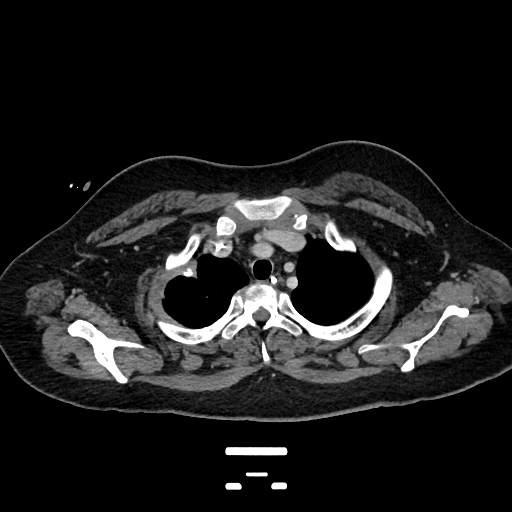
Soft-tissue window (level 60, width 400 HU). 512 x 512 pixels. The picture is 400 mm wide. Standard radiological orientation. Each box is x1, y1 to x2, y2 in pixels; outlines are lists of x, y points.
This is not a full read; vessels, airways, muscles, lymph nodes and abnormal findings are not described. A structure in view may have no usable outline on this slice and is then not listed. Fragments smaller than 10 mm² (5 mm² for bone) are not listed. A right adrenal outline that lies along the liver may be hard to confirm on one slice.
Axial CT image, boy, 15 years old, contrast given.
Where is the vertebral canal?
At x1=254 y1=308 x2=269 y2=324.
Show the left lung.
Outline [311, 240, 321, 240, 336, 252, 358, 255, 371, 272, 371, 288, 365, 300, 347, 316, 334, 323, 315, 323, 305, 317, 292, 302, 292, 293, 298, 286, 298, 261].
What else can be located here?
Right lung: outline [208, 255, 232, 260, 245, 273, 247, 282, 231, 294, 227, 308, 214, 321, 201, 327, 192, 327, 174, 318, 164, 307, 166, 287, 179, 277, 196, 280, 198, 261]
Esophagus: x1=268 y1=273 x2=280 y2=286
Bone: outline [77, 320, 89, 322, 97, 330, 110, 339, 132, 342, 142, 346, 129, 347, 118, 345, 113, 349, 112, 354, 114, 362, 122, 375, 127, 379, 125, 382, 122, 383, 118, 381, 111, 372, 96, 359, 93, 346, 85, 338, 80, 336, 73, 336, 69, 333, 68, 327]; outline [385, 269, 391, 275, 391, 284, 383, 304, 363, 328, 341, 339, 331, 340, 313, 336, 304, 326, 285, 313, 293, 312, 285, 301, 281, 308, 277, 308, 277, 312, 301, 329, 298, 334, 274, 325, 264, 328, 270, 313, 262, 305, 252, 313, 255, 324, 247, 323, 229, 338, 223, 337, 222, 332, 237, 317, 236, 315, 210, 339, 193, 344, 173, 339, 159, 324, 163, 322, 189, 330, 208, 327, 225, 314, 234, 296, 239, 296, 243, 302, 251, 300, 263, 292, 258, 286, 265, 285, 274, 290, 277, 301, 280, 294, 286, 294, 293, 308, 312, 324, 322, 327, 335, 326, 358, 312, 372, 298, 376, 282] with a hole [235, 300, 244, 309, 240, 316, 237, 312, 230, 314]; outline [195, 235, 198, 237, 198, 243, 197, 247, 189, 259, 182, 264, 168, 269, 166, 267, 166, 261, 168, 257, 171, 255, 177, 256, 180, 254, 185, 249, 190, 238]; x1=216 y1=217 x2=235 y2=235; x1=235 y1=196 x2=290 y2=219; x1=247 y1=286 x2=256 y2=295; x1=262 y1=344 x2=269 y2=361; x1=294 y1=215 x2=306 y2=229; outline [329, 223, 331, 223, 334, 226, 337, 234, 342, 240, 349, 240, 353, 243, 355, 247, 354, 250, 337, 249, 329, 243, 326, 237, 326, 227]; x1=358 y1=344 x2=378 y2=353; outline [449, 305, 455, 305, 459, 308, 466, 308, 468, 314, 465, 317, 460, 317, 455, 314, 446, 317, 439, 325, 436, 332, 418, 348, 413, 359, 413, 367, 407, 371, 403, 371, 401, 368, 402, 366, 410, 358, 409, 350, 405, 348, 403, 345, 418, 341, 427, 335, 435, 327, 445, 309]
Body surface (skin): outline [344, 140, 372, 142, 405, 156, 433, 181, 467, 220, 511, 247, 509, 371, 435, 399, 304, 421, 253, 421, 80, 407, 30, 386, 1, 354, 1, 271, 69, 219, 93, 190, 122, 170, 158, 156, 187, 156, 243, 166, 269, 164]